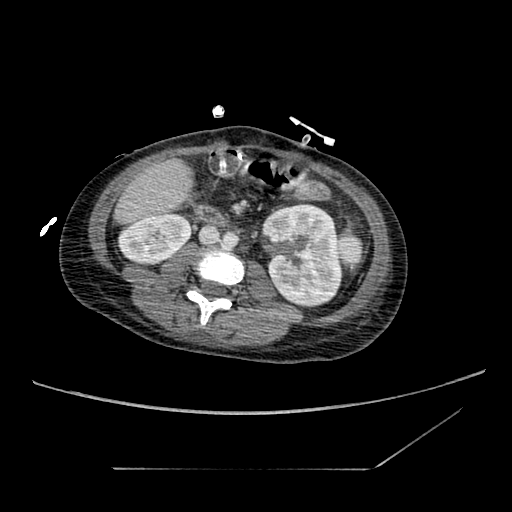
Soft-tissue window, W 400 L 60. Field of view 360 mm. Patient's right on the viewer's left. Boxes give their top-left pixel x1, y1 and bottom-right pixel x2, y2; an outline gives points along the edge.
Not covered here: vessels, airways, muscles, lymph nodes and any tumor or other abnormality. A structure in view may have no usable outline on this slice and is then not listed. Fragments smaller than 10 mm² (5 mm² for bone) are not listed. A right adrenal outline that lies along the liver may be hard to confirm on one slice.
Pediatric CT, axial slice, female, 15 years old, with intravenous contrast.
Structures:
The liver is at outline [171, 158, 184, 160, 192, 169, 192, 187, 187, 198, 174, 209, 124, 224, 116, 223, 114, 211, 128, 184, 148, 168]; 16.7 cm². Spleen: outline [346, 227, 352, 229, 358, 235, 362, 248, 360, 259, 352, 269, 348, 268, 343, 263, 339, 252, 338, 239, 341, 232]; 3.8 cm². The stomach is at outline [251, 158, 295, 160, 305, 166, 307, 169, 307, 175, 305, 179, 291, 191, 271, 189, 259, 183, 248, 181, 240, 176, 240, 167, 245, 161]; 8.7 cm². The duodenum is at outline [199, 203, 210, 205, 218, 210, 228, 221, 228, 225, 226, 227, 222, 227, 219, 225, 205, 222, 200, 219, 193, 211, 193, 206]; 2.6 cm². Small intestine: outline [221, 146, 238, 147, 241, 149, 242, 152, 241, 161, 237, 171, 232, 176, 226, 178, 214, 175, 208, 168, 209, 153, 212, 149]; outline [311, 179, 319, 180, 328, 187, 330, 192, 330, 198, 328, 200, 303, 201, 294, 198, 294, 192, 307, 180]; 7.8 cm². Right kidney at outline [163, 214, 175, 214, 183, 217, 189, 223, 191, 229, 188, 239, 171, 255, 156, 263, 141, 264, 126, 257, 119, 246, 118, 238, 120, 233, 136, 222]; 13.4 cm². The left kidney is at outline [299, 204, 321, 209, 330, 217, 335, 228, 340, 281, 335, 293, 316, 306, 299, 305, 285, 298, 269, 273, 270, 261, 276, 255, 283, 254, 291, 260, 299, 251, 289, 241, 267, 237, 262, 230, 264, 222, 274, 212]; 29.1 cm². The bones are at outline [190, 290, 196, 291, 209, 302, 212, 302, 216, 299, 224, 298, 229, 300, 231, 302, 231, 305, 228, 309, 215, 309, 209, 315, 207, 321, 204, 324, 202, 324, 200, 321, 201, 309, 199, 304, 190, 299, 187, 295, 187, 293]; outline [212, 252, 229, 253, 231, 256, 240, 261, 243, 267, 243, 274, 241, 279, 233, 284, 225, 284, 213, 279, 207, 279, 203, 277, 200, 273, 199, 264, 206, 256, 206, 254]; x1=223 y1=247 x2=228 y2=249. Skin surface: outline [217, 126, 259, 128, 297, 141, 302, 146, 315, 147, 358, 170, 384, 196, 403, 234, 407, 275, 395, 315, 370, 344, 341, 359, 301, 363, 264, 363, 197, 353, 148, 340, 85, 306, 72, 294, 60, 269, 60, 231, 83, 188, 99, 172, 132, 150].